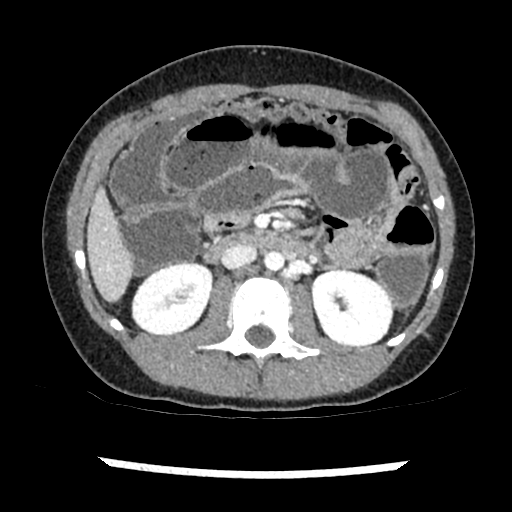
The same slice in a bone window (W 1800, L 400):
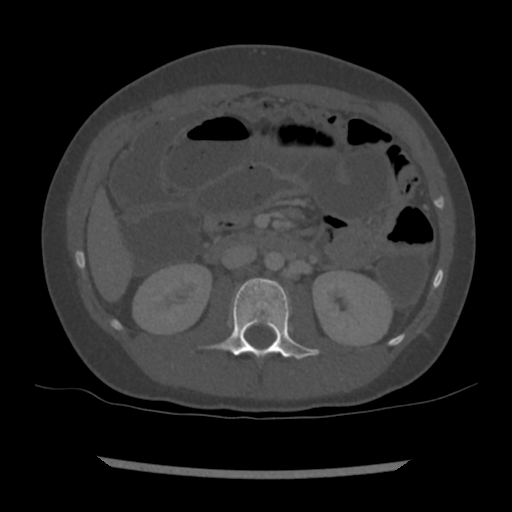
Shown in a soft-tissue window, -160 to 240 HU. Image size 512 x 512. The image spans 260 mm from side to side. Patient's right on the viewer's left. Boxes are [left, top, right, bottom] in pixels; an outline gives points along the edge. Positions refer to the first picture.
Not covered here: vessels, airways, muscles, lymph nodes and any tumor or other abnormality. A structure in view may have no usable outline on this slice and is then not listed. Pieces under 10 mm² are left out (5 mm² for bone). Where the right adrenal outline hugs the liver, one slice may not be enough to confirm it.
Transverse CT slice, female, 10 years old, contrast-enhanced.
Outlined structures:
Liver: outline 100,185 111,207 119,238 132,262 129,282 120,297 114,301 106,300 98,289 92,274 88,253 90,213
Large intestine: outline 253,97 271,98 281,107 294,102 309,108 326,109 345,118 359,114 386,127 393,140 384,145 353,149 339,144 319,121 300,123 290,114 274,123 263,114 251,120 235,111 223,110 190,125 167,148 161,161 161,174 165,185 188,200 199,212 201,229 197,252 192,257 136,276 135,259 121,230 121,213 109,190 115,159 129,152 137,133 159,120 222,102; [375, 254, 426, 311]
Right kidney: outline 182,263 199,264 210,271 212,283 206,305 200,317 186,329 171,334 151,333 134,320 133,299 150,275 162,268
Small intestine: outline 226,111 251,122 264,117 274,125 286,117 298,124 317,122 330,133 336,144 350,150 376,149 398,142 421,175 411,201 421,207 435,228 431,254 427,257 413,251 395,252 379,257 361,269 333,267 321,271 310,244 320,230 322,211 311,195 303,193 279,197 255,213 249,225 227,229 210,238 203,230 199,208 167,184 163,163 169,149 183,132 with a hole 379,207 385,209 382,224 377,228 366,228 361,222 363,218
Duodenum: outline 248,229 258,229 276,235 297,236 307,243 309,252 305,257 301,258 293,251 286,248 261,251 254,245 248,243 235,243 226,247 216,261 210,263 205,261 204,253 208,248 232,232
Spinal canal: [245, 325, 274, 348]
Left kidney: outline 335,269 350,270 368,277 382,288 389,299 391,320 386,333 377,342 364,346 346,345 331,339 322,329 314,308 312,285 321,274
Bones: [75, 250, 85, 269]; [110, 319, 122, 329]; outline 251,278 275,280 283,288 287,295 289,336 302,346 319,350 316,355 297,359 273,352 257,357 251,352 234,355 229,350 205,347 218,344 231,334 235,322 232,310 235,293 with a hole 259,322 270,327 275,334 275,339 263,349 254,347 244,337 244,332 251,325; [388, 334, 404, 345]; [432, 268, 443, 288]; [434, 196, 443, 208]
Skin surface: outline 234,45 310,50 355,64 391,80 425,110 459,166 469,194 474,225 473,267 461,311 444,347 428,368 411,382 379,398 344,407 248,412 198,409 131,397 113,389 94,374 74,348 56,312 44,270 42,225 50,185 74,136 101,104 138,78 184,56